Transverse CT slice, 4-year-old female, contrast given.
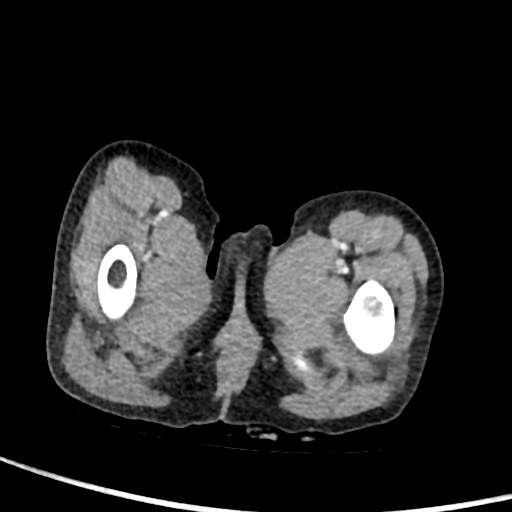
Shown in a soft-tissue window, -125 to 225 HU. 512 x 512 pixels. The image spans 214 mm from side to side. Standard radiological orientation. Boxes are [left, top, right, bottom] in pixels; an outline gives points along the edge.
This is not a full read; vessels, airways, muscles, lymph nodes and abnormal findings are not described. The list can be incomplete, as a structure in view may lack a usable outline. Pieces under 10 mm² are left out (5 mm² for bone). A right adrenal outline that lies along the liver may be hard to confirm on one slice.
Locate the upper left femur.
Outline 369,280 377,282 387,291 394,310 393,338 385,349 373,354 362,352 354,344 346,331 343,318 357,290.
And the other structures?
- Upper right femur: outline 117,244 125,245 133,257 136,266 136,284 134,298 130,306 122,315 112,319 105,313 100,304 97,292 97,275 102,258 110,248
- Remaining bones: [294, 357, 307, 370]
- Body surface (skin): outline 127,139 148,142 172,153 192,167 202,179 218,218 212,249 206,259 205,271 211,279 217,272 221,244 230,235 264,224 270,230 272,244 277,247 291,234 296,212 319,196 344,190 372,190 393,196 413,209 435,241 444,282 435,334 418,387 404,409 379,425 327,437 316,431 286,432 265,423 232,426 222,420 171,428 109,415 67,394 54,379 46,353 58,229 71,189 87,161 104,146